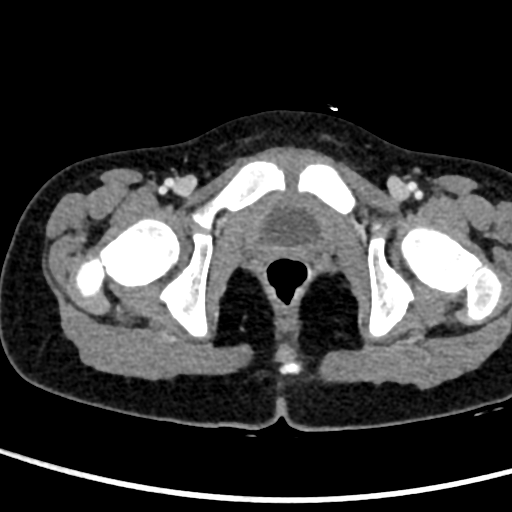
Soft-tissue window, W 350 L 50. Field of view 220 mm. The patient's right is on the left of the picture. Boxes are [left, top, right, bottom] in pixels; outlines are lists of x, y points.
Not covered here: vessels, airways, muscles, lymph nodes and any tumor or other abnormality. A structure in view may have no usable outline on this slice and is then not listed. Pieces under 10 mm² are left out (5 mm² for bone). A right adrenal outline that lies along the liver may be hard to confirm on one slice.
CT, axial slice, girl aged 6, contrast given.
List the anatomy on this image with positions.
Bladder: outline 277,194 304,196 322,208 331,226 330,238 325,248 318,251 282,252 263,249 251,242 250,231 256,216 264,204
Rectum: [264, 255, 311, 313]
Uterus with cervix: [263, 252, 278, 260]
Upper right femur: [77, 259, 103, 295]; outline 141,221 156,221 168,227 177,243 177,255 169,267 155,279 139,284 122,283 107,272 101,253 121,234
Upper left femur: outline 418,228 440,232 472,255 478,261 479,268 494,273 499,293 494,305 486,314 476,317 469,312 469,281 458,290 446,290 425,282 412,270 402,251 402,244 406,236
Remaining bones: outline 197,233 209,235 212,247 204,294 206,332 201,336 190,333 172,315 167,304 160,297 164,289 189,265 195,248 193,237; outline 262,161 272,163 282,172 284,181 283,189 271,189 250,204 234,211 224,206 219,208 213,214 208,228 203,227 194,219 196,214 202,215 204,213 243,167 253,162; outline 317,164 332,168 350,192 354,199 354,204 348,212 339,212 314,193 306,190 299,190 298,184 300,174 309,165; outline 376,238 383,239 383,254 386,263 407,284 413,296 413,299 408,302 402,317 387,332 379,336 373,335 369,328 372,291 368,256 370,243
Body surface (skin): outline 270,110 324,112 353,122 406,148 469,158 510,169 510,403 483,412 374,429 307,432 276,426 240,434 143,419 71,401 34,386 1,355 1,254 23,210 42,185 67,166 92,156 179,142 226,121